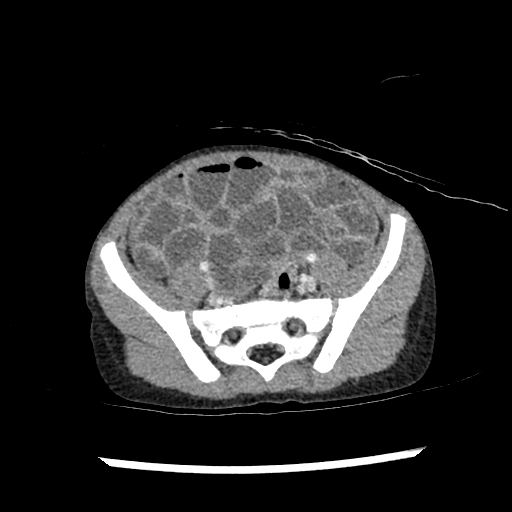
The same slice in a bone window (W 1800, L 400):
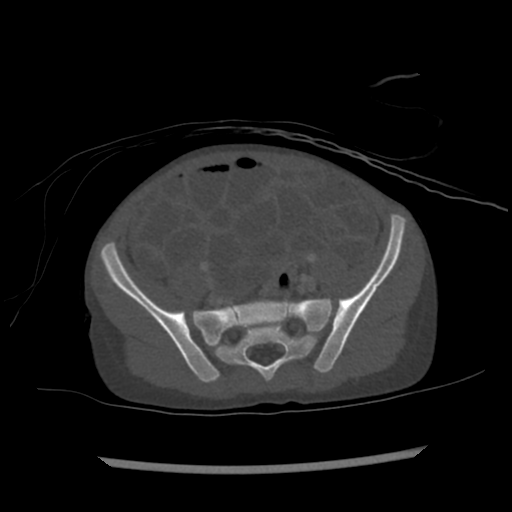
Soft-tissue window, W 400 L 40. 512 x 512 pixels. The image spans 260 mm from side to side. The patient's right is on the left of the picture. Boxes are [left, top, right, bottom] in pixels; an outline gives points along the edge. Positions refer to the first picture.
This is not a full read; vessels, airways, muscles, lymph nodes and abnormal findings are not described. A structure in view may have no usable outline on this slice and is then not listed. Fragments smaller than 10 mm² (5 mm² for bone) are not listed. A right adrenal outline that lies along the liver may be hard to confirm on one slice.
Axial CT image, female aged 5, with intravenous contrast.
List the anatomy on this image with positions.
- Small bowel: outline 242,156 302,164 327,170 348,180 363,195 377,218 377,233 369,253 358,263 351,264 330,251 311,249 300,260 284,260 263,281 252,299 241,302 234,301 218,288 211,266 204,259 181,265 164,277 152,277 140,270 130,250 129,227 143,199 155,187 178,174
- Large bowel: outline 286,262 289,263 293,269 295,280 293,290 289,294 284,296 261,295 260,290 263,285
- Bone: outline 109,242 115,244 117,254 134,283 156,305 167,311 183,311 185,313 191,338 219,372 216,379 208,382 199,379 188,366 167,332 141,305 111,280 100,256 101,249; outline 318,298 329,298 332,313 319,331 311,333 316,337 313,347 303,357 281,364 268,380 251,366 227,363 220,359 215,353 217,347 205,342 192,319 195,310 211,310 262,300 298,302 with a hole 292,315 306,323 309,334 290,338 282,331 280,322 with a hole 234,325 247,329 244,337 234,347 219,346 221,333 with a hole 267,341 281,344 285,354 266,366 247,357 245,351 248,347; outline 391,214 398,214 406,220 398,258 359,315 333,366 326,372 320,372 313,366 332,329 338,300 357,293 379,265 389,237
- Body surface (skin): outline 252,144 290,146 326,158 368,182 412,216 427,245 436,287 433,352 427,369 415,383 397,391 350,400 221,410 137,403 118,396 107,386 92,350 85,295 86,263 98,232 134,189 172,161 203,148